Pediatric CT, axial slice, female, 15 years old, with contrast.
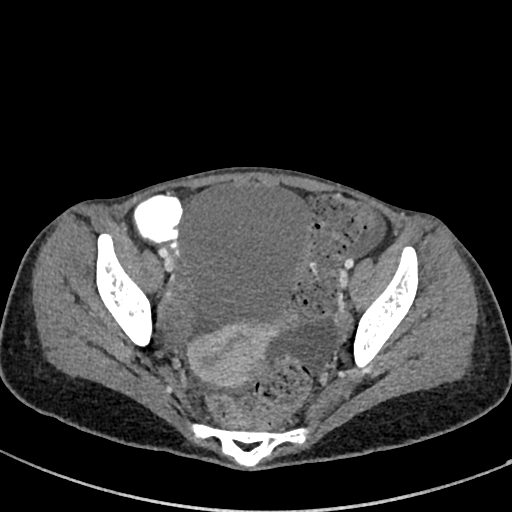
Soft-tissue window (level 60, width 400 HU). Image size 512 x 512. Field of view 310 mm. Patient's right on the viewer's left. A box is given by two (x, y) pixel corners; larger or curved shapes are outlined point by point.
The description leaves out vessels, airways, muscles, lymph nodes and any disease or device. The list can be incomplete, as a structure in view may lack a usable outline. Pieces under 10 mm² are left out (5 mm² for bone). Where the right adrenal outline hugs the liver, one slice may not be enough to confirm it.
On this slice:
- Small intestine: (133, 194)-(182, 259); 8.0 cm²
- Large intestine: outline (283, 356) (296, 358) (304, 363) (311, 371) (314, 380) (311, 391) (305, 400) (288, 416) (280, 409) (259, 402) (252, 393) (245, 393) (242, 390) (245, 380) (257, 362) (261, 360) (272, 362); outline (322, 193) (342, 194) (367, 204) (378, 213) (380, 223) (360, 236) (341, 261) (337, 272) (338, 295) (333, 311) (327, 315) (304, 318) (285, 327) (282, 318) (310, 242) (312, 220) (306, 198); 33.9 cm²
- Urinary bladder: outline (230, 182) (284, 188) (299, 197) (308, 210) (307, 244) (281, 317) (273, 327) (250, 319) (210, 319) (199, 310) (190, 290) (179, 243) (182, 221) (198, 193); 55.2 cm²
- Rectum: (205, 393)-(285, 430); 7.8 cm²
- Uterus and cervix: outline (237, 322) (250, 322) (266, 329) (278, 329) (280, 333) (268, 341) (265, 355) (252, 364) (240, 384) (223, 386) (203, 380) (195, 373) (188, 361) (189, 346) (198, 337); 14.4 cm²
- Gonads (ovaries): (161, 298)-(194, 344); (287, 317)-(340, 368); 12.2 cm²
- Bones: outline (102, 234) (108, 234) (111, 237) (119, 264) (149, 302) (151, 333) (149, 341) (145, 345) (138, 345) (132, 341) (106, 307) (99, 294) (96, 283) (97, 242); outline (195, 424) (226, 431) (267, 432) (275, 434) (282, 434) (302, 428) (305, 431) (303, 433) (305, 438) (301, 443) (296, 441) (283, 441) (277, 444) (267, 455) (262, 457) (255, 464) (244, 465) (222, 450) (221, 440) (217, 436) (211, 435) (203, 438) (197, 436) (193, 430) with a hole (235, 439) (245, 443) (259, 441) (260, 444) (247, 452) (234, 443) (233, 441); outline (408, 246) (413, 248) (417, 260) (417, 287) (413, 301) (377, 353) (364, 366) (360, 367) (354, 357) (354, 342) (360, 319) (392, 280) (403, 249)
- Skin surface: outline (237, 166) (281, 168) (318, 176) (390, 204) (429, 214) (443, 223) (479, 265) (510, 328) (510, 393) (474, 421) (419, 443) (348, 459) (239, 473) (203, 461) (131, 447) (86, 433) (29, 407) (1, 384) (1, 309) (24, 254) (49, 223) (70, 207) (86, 200) (123, 196) (182, 176)